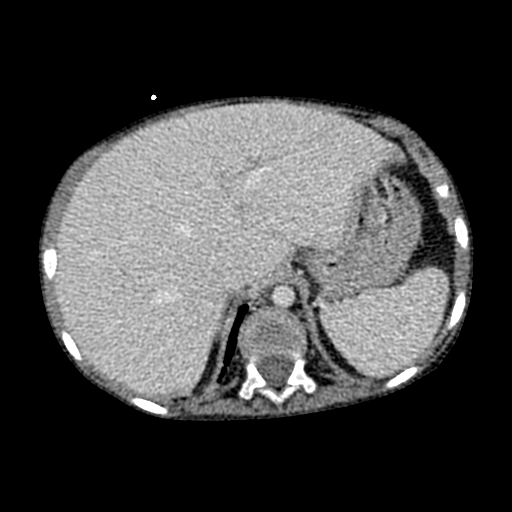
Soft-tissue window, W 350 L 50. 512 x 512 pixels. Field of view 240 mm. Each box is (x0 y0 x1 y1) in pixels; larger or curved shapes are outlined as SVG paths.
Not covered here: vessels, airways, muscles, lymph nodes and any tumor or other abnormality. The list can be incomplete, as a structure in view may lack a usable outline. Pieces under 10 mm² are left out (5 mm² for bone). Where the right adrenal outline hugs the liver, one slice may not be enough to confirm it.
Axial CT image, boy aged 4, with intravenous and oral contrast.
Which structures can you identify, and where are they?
The spinal canal is at outline M272 354H282L286 356L290 361V370L287 379L284 383L278 386L269 384L264 379L259 370L260 363L263 358Z. Right lung: (227 327 235 357); (237 307 244 322). The liver is at outline M250 102L303 106L344 116L398 145L406 159L356 178L343 238L335 248L322 250L296 245L272 273L229 293L203 369L192 391L163 395L142 393L95 368L66 327L56 294V250L65 209L91 166L130 134L194 112Z. Spleen at outline M425 267L441 270L448 280L444 312L435 335L416 360L390 375L376 378L358 372L328 335L319 309L329 302L357 297L369 288L399 285L414 270Z. The stomach is at outline M382 171L401 179L422 209L410 261L392 283L366 285L360 291L340 298L323 297L320 285L309 268L295 258L303 248L314 253L337 251L348 234L358 185L368 176Z. Skeleton at (44 249 55 277); (62 332 80 359); (133 398 165 413); outline M251 363L253 364L265 383L260 387H256L253 390L251 397L246 399L240 395V390L249 378L247 367Z; outline M298 360H301L303 362V373L314 385V388L311 391H307L304 385L299 383L295 385L293 387L294 389L283 397L280 401L273 399L268 394L264 393L265 390H269L277 397H281L286 389L292 386L288 383V379Z; (388 367 416 386); (437 185 447 196); (450 293 464 326); (455 218 467 247). Outer skin contour: outline M261 95L320 98L372 108L402 121L432 148L457 185L471 227L473 275L465 319L451 349L432 371L402 389L370 401L272 419L188 421L148 415L119 401L85 378L54 335L44 307L38 269L39 235L46 207L71 163L91 145L127 124L158 110L189 102Z.